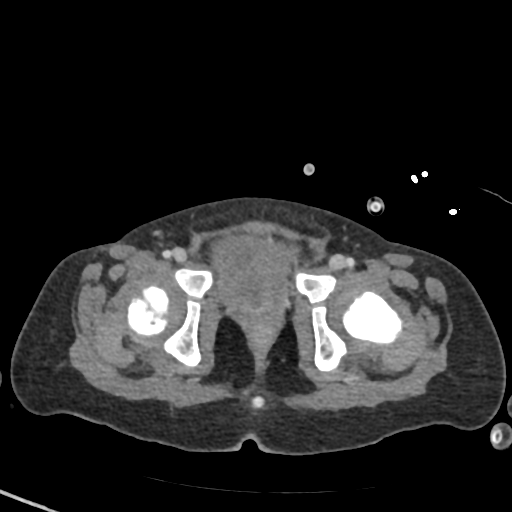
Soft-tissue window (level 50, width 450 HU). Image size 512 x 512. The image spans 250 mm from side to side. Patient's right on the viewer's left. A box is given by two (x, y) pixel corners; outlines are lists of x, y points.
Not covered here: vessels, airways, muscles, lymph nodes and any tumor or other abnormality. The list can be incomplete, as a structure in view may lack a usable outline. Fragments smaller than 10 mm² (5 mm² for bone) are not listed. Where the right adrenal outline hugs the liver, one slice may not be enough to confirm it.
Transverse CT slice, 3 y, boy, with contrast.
On this slice:
Urinary bladder: outline (238, 233) (269, 236) (292, 242) (299, 247) (287, 276) (285, 301) (273, 313) (235, 311) (224, 305) (219, 298) (212, 247) (217, 239); 13.4 cm²
Rectum: outline (253, 323) (270, 324) (274, 329) (271, 341) (267, 349) (263, 352) (256, 352) (250, 347) (247, 336) (247, 329); 1.6 cm²
Right femoral head: outline (133, 298) (138, 298) (146, 304) (144, 308) (145, 312) (150, 311) (155, 318) (157, 317) (161, 320) (164, 319) (166, 321) (166, 324) (161, 331) (153, 334) (141, 334) (136, 332) (130, 326) (128, 321) (128, 307); outline (150, 286) (162, 289) (167, 296) (167, 310) (165, 313) (161, 315) (159, 315) (155, 311) (144, 297) (143, 290); 3.4 cm²
Left proximal femur: outline (365, 292) (371, 292) (379, 296) (398, 316) (401, 330) (395, 335) (393, 341) (379, 342) (357, 338) (346, 329) (343, 322) (344, 313) (351, 304); 5.1 cm²
Other bones: (145, 305)-(154, 312); outline (191, 300) (196, 302) (199, 306) (199, 318) (197, 323) (197, 346) (199, 351) (199, 360) (195, 365) (187, 365) (183, 363) (169, 353) (164, 347) (165, 342) (183, 325) (188, 311) (188, 303); outline (180, 270) (206, 271) (211, 276) (211, 284) (200, 297) (192, 297) (180, 286) (176, 279) (176, 273); (252, 397)-(263, 407); outline (299, 274) (330, 276) (334, 279) (335, 284) (332, 290) (324, 299) (319, 302) (313, 302) (305, 294) (299, 291) (296, 285) (296, 278); outline (317, 306) (322, 306) (324, 308) (325, 321) (328, 327) (337, 335) (345, 346) (345, 352) (336, 366) (328, 371) (321, 370) (316, 365) (314, 360) (316, 342) (314, 336) (312, 312)
Skin surface: outline (251, 196) (289, 200) (328, 210) (364, 224) (390, 240) (429, 252) (452, 264) (479, 295) (501, 344) (510, 375) (510, 389) (506, 388) (500, 409) (484, 428) (510, 447) (497, 445) (486, 433) (476, 429) (435, 425) (397, 433) (355, 449) (309, 455) (282, 455) (250, 445) (229, 451) (188, 451) (137, 439) (77, 417) (35, 413) (18, 402) (8, 380) (14, 347) (46, 279) (65, 258) (115, 240) (167, 214) (217, 200)